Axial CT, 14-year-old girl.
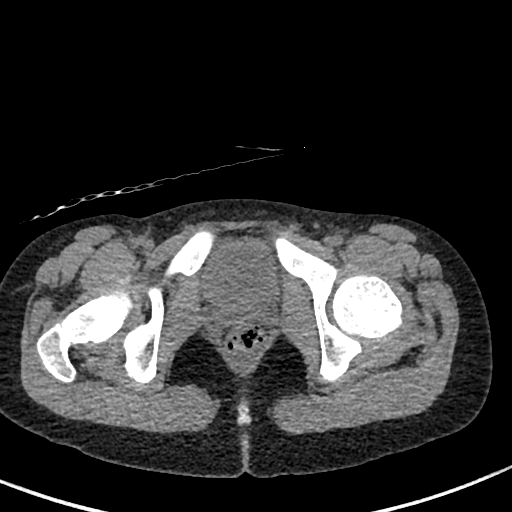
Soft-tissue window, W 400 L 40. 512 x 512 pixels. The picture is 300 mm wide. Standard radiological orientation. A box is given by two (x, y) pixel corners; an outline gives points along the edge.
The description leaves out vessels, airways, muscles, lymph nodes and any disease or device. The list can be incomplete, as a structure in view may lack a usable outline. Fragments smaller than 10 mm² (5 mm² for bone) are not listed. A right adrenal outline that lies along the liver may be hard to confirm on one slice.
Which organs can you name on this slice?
Right proximal femur, urinary bladder, uterus and cervix, rectum and left proximal femur.
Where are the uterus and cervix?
At (213, 305)-(272, 321); about 2.8 cm² on this slice.
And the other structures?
- Right proximal femur: outline (113, 290) (125, 291) (133, 302) (120, 328) (108, 339) (99, 343) (72, 343) (67, 348) (67, 358) (75, 369) (76, 375) (68, 382) (57, 379) (48, 371) (42, 360) (37, 348) (38, 339) (69, 312); about 14.1 cm² on this slice
- Urinary bladder: outline (243, 238) (263, 240) (272, 248) (276, 261) (278, 301) (223, 305) (207, 302) (201, 295) (200, 279) (210, 255) (221, 242); about 15.7 cm² on this slice
- Rectum: (224, 323)-(266, 367); about 4.9 cm² on this slice
- Left proximal femur: outline (366, 274) (377, 276) (390, 286) (399, 300) (402, 312) (402, 322) (398, 327) (373, 338) (362, 337) (341, 329) (335, 321) (332, 309) (333, 297) (338, 286) (348, 278); about 12.2 cm² on this slice
- Other bones: outline (154, 288) (159, 290) (163, 305) (163, 319) (156, 355) (156, 371) (155, 375) (147, 382) (139, 382) (128, 374) (125, 367) (126, 353) (124, 340) (130, 332) (146, 324) (151, 319) (152, 302) (149, 291); outline (200, 232) (206, 232) (211, 236) (211, 245) (198, 269) (190, 275) (186, 275) (180, 271) (169, 273) (168, 270) (176, 254) (192, 237); outline (279, 238) (319, 258) (336, 271) (325, 302) (325, 314) (328, 322) (358, 342) (361, 350) (348, 362) (345, 371) (334, 380) (328, 380) (320, 373) (322, 348) (314, 311) (313, 293) (303, 278) (295, 276) (283, 266) (276, 247) (276, 241)
- Outer skin contour: outline (225, 198) (270, 200) (332, 212) (398, 216) (422, 224) (445, 239) (473, 274) (489, 320) (492, 373) (487, 396) (476, 416) (446, 437) (354, 467) (307, 475) (229, 478) (189, 477) (115, 465) (52, 443) (1, 416) (0, 281) (1, 275) (30, 242) (50, 228) (77, 218) (99, 214) (145, 216) (183, 204)